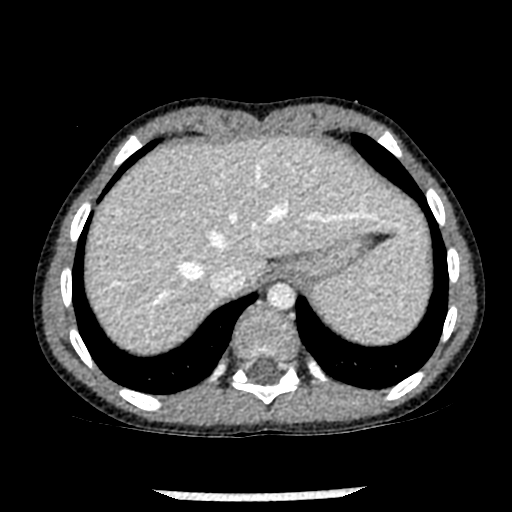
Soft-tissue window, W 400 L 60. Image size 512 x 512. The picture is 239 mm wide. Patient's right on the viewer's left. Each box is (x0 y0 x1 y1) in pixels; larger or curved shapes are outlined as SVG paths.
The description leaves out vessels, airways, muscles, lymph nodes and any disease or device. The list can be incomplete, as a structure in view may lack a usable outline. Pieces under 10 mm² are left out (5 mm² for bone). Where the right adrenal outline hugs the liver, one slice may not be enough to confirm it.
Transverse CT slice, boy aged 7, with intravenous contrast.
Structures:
- Right lung: outline M82 239L81 287L85 303L105 339L130 358H161L181 348L219 308L254 295V299L235 318L225 348L206 375L182 389L154 393L123 385L100 368L80 334L72 298V274Z; outline M153 142H155V144L151 148H149L143 154L140 155L127 168H125L120 173L119 176L116 177V175L130 157Z
- Liver: outline M274 137L322 140L358 155L420 208L431 244L405 232H362L335 237L313 249L270 259L252 282L247 281L239 267L227 265L206 278L208 289L221 297L222 303L212 309L179 345L143 356L117 347L100 325L84 286L86 238L101 201L130 167L161 142L219 143Z
- Vertebral canal: (247 358 283 383)
- Stomach: outline M357 235L370 236L373 240L372 245L360 252L345 267L337 271L312 279H302L287 273L281 266L280 261L283 258L317 250L332 241L343 240Z
- Left lung: outline M356 134H362L384 148L411 177L439 231L447 266L445 316L433 350L412 373L382 387H362L331 375L304 344L296 314V303L303 298L321 325L334 336L358 348L377 350L407 340L420 327L430 309L436 288V266L432 228L426 212L415 197L379 171L355 147L353 136Z
- Spleen: outline M401 234L417 237L431 253V283L421 317L408 333L391 343L365 345L343 336L316 311L310 296L312 286L322 278L343 271L390 236Z
- Bone: (60 268 71 306); (70 203 89 241); (70 329 92 367); (114 136 141 164); outline M123 389L151 396L156 399L160 405L154 410H144L139 408L124 399L120 395V391Z; (214 364 225 378); outline M291 367L298 379L296 388L293 391L278 394L268 403H265L251 392L235 388L232 384L234 381V375L239 370H241L246 377V383L262 386H273L279 383L280 379L287 373Z; (309 362 325 381); (378 132 401 156); (386 372 422 399); (426 189 445 225); (443 306 457 340); (447 248 459 281)
- Body surface (skin): outline M309 96L350 100L386 116L414 142L459 203L479 252L485 295L479 331L458 369L438 393L412 412L384 425L344 433H262L223 437L174 435L130 427L92 406L62 380L46 359L33 317L34 282L40 255L50 228L77 181L118 131L142 114L164 104L189 98L270 102Z